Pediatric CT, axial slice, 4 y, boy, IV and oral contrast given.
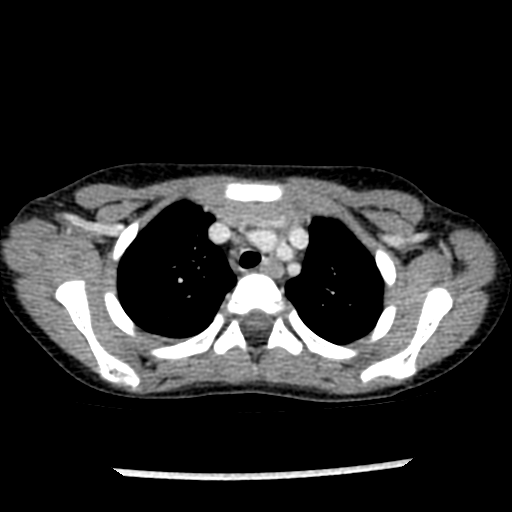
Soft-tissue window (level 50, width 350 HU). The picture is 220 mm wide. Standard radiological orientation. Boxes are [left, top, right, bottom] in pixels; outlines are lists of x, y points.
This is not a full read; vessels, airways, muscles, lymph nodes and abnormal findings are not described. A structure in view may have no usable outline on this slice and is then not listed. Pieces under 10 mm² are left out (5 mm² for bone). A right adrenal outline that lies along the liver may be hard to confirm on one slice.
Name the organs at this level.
Right lung, thymus, spinal canal, esophagus and left lung.
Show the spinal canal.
Outline 253,309 260,309 264,311 273,320 271,331 267,339 257,344 248,342 242,331 242,320 244,316.
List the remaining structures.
Right lung: outline 181,201 197,206 213,218 206,228 207,239 223,253 235,280 206,327 192,335 171,337 144,329 128,315 119,296 118,268 138,235 162,211; 20.6 cm²
Thymus: outline 236,204 276,205 285,209 289,217 286,223 279,226 266,226 255,223 238,226 227,225 222,219 223,213 225,210; 2.4 cm²
Esophagus: [259, 255, 284, 277]
Left lung: outline 316,219 335,222 345,229 369,254 382,283 380,311 375,323 363,335 342,343 330,341 312,330 286,294 288,282 302,272 310,244 310,227; 15.0 cm²
Bones: outline 76,280 81,280 84,283 90,325 95,339 108,354 127,365 133,371 139,380 135,386 121,379 112,381 102,375 87,338 73,322 66,307 57,299 57,289 65,282; outline 107,293 111,293 115,297 121,308 131,321 133,332 132,334 129,334 118,327 110,317 105,303 105,295; [113, 223, 137, 259]; outline 219,314 222,317 223,321 213,337 211,343 204,351 180,358 164,358 159,357 153,353 154,350 159,348 173,346 197,336 207,329; outline 233,321 237,322 239,330 243,336 245,346 241,347 236,344 227,349 223,353 217,353 214,349 214,345; outline 230,184 255,184 265,186 277,186 280,189 281,194 278,198 270,201 237,200 232,199 226,195 226,190; outline 250,274 261,274 267,276 274,283 281,296 280,309 272,313 268,313 255,307 245,313 237,313 228,309 228,304 239,281; outline 279,318 281,319 285,328 301,344 301,349 298,353 294,354 281,346 274,346 270,348 268,347 268,340 274,324; outline 293,310 295,311 303,324 318,337 334,345 347,348 353,351 354,354 347,358 337,359 329,358 312,351 295,330 290,321 289,315; outline 435,288 444,289 449,294 452,303 431,335 420,346 415,357 415,369 413,373 401,378 382,374 364,381 361,375 366,369 398,354 411,343 428,292; [372, 306, 395, 340]; [376, 250, 395, 284]
Skin surface: outline 138,162 360,165 392,172 438,202 468,216 487,232 510,260 510,301 489,335 456,367 429,383 382,399 318,403 245,394 143,400 103,393 80,382 58,365 1,300 1,225 30,201 85,175 111,166